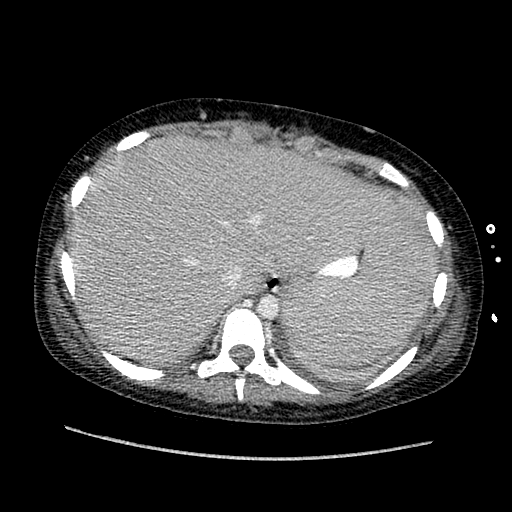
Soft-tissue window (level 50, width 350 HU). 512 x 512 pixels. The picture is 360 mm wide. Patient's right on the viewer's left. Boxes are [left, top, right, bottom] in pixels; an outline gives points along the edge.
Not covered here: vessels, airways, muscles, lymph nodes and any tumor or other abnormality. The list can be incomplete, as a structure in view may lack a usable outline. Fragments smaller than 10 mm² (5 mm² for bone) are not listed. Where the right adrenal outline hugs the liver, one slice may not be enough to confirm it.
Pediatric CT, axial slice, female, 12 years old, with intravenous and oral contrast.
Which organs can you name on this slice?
Liver, vertebral canal, esophagus, spleen and stomach.
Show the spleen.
Outline 411,218 417,219 430,234 435,256 431,294 413,327 388,352 361,367 339,369 312,358 296,340 285,314 285,299 290,285 305,279 333,281 379,275 399,256.
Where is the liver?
Outline 174,136 278,148 391,190 403,203 406,214 405,230 395,259 380,272 367,277 359,273 361,257 355,252 340,255 314,270 265,275 228,304 201,345 181,359 146,362 116,353 93,330 78,295 72,267 76,220 90,186 110,164 141,144.
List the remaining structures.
Vertebral canal: outline 237,344 246,344 252,348 254,355 250,362 244,365 239,365 230,358 228,352 233,346
Esophagus: outline 270,275 281,276 284,280 284,284 277,291 268,293 264,292 261,289 261,282 263,279
Stomach: outline 354,254 358,258 358,266 356,271 351,276 316,277 316,272 326,265 340,258
Bone: outline 64,252 71,259 74,280 73,295 69,291 62,273 61,258; outline 84,176 87,176 91,182 81,201 75,206 73,206 71,201 72,190 76,183; outline 104,353 116,356 121,360 139,367 158,370 161,372 162,375 153,380 138,380 131,378 115,368 108,361; outline 140,132 144,132 148,135 143,141 137,145 124,150 117,149 118,144 122,140 132,134; outline 236,309 242,309 255,315 259,320 264,337 262,349 266,363 277,369 278,361 281,362 297,376 312,385 318,393 304,392 281,380 274,385 268,383 259,374 248,371 245,368 253,360 255,353 249,345 244,343 233,345 228,350 228,356 238,367 236,370 219,371 203,377 198,375 198,368 202,362 214,360 219,355 227,315; [235, 378, 244, 399]; outline 413,347 416,349 416,352 411,361 401,371 383,383 374,387 367,388 392,364; outline 386,163 396,170 405,179 407,185 401,185 380,173 384,164; outline 429,212 431,212 436,217 442,228 443,240 439,245 435,242 427,225 426,215; outline 441,273 446,275 446,289 442,301 437,306 433,300 433,288 436,278
Body surface (skin): outline 186,98 276,104 353,122 404,145 445,179 473,226 483,267 483,300 475,343 467,364 449,384 413,401 345,421 322,425 265,425 184,415 145,405 82,379 51,355 36,324 34,271 42,216 58,176 86,142 117,120 148,106